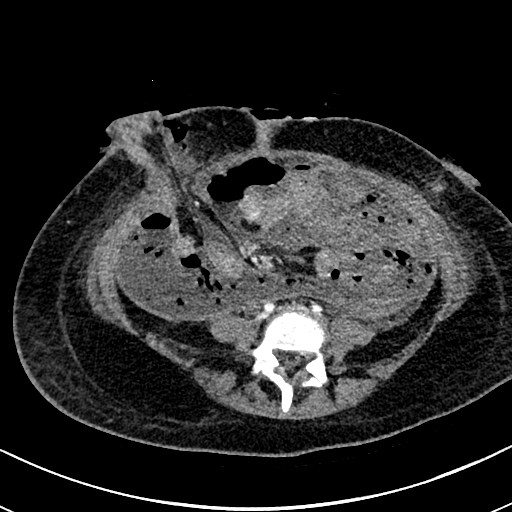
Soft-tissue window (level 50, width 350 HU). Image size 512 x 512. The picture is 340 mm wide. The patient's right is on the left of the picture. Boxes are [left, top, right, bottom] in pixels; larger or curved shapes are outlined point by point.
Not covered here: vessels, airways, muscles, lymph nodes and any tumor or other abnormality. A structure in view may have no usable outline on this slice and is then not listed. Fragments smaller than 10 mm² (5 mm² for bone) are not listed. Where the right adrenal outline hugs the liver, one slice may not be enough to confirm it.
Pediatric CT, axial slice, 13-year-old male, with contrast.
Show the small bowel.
Outline 135,134 141,135 141,142 143,146 171,184 174,195 177,228 181,234 190,239 193,246 190,251 183,255 179,255 176,251 172,219 162,205 160,190 156,179 142,164 131,159 127,153 126,146 128,141; [203, 239, 243, 279]; outline 295,162 309,163 316,169 319,182 325,191 325,200 319,210 307,218 288,215 269,227 259,226 248,221 240,210 240,202 244,198 246,190 255,186 267,187 281,183 290,166; [314, 251, 338, 279].
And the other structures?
Bone: outline 293,312 314,321 323,333 317,351 321,355 326,379 319,386 304,385 314,376 306,369 306,366 318,357 315,351 275,347 271,351 278,364 272,371 291,387 292,392 291,402 287,410 284,411 280,387 261,370 257,372 254,370 257,360 254,351 264,340 270,324 285,313
Body surface (skin): outline 194,106 247,108 263,116 359,118 387,126 431,152 457,161 472,175 482,193 511,221 511,380 459,411 393,437 290,458 175,451 143,445 97,431 58,410 29,379 14,341 12,305 25,257 48,217 96,162 114,119 140,110 173,114